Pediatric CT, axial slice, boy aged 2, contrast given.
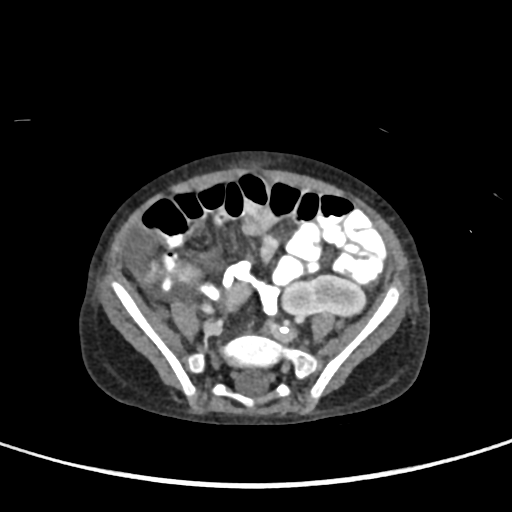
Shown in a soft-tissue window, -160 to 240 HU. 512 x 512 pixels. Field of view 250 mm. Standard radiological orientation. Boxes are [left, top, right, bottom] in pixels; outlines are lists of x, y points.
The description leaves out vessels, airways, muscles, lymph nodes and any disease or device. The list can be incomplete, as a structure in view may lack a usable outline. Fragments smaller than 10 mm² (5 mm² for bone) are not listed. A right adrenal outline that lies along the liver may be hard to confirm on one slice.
Anatomy:
Small bowel: outline 244,172 259,174 269,185 280,180 305,190 349,198 383,239 386,258 380,274 370,283 361,285 332,270 330,265 336,250 326,245 317,272 302,275 281,289 275,315 263,311 257,291 242,280 234,281 217,301 179,283 166,292 145,287 142,279 146,268 164,247 152,232 140,224 142,211 169,194 200,189; area 52.8 cm²
Large bowel: outline 239,282 247,284 251,288 251,292 246,301 238,310 234,312 229,312 225,306 225,298 231,288 236,283; area 1.3 cm²
Left kidney: outline 321,275 340,277 360,288 365,295 363,308 351,316 343,316 326,310 298,315 289,313 283,308 281,303 282,293 290,284 309,281; area 6.5 cm²
Bone: outline 114,282 119,284 126,291 147,323 179,362 191,385 194,388 194,391 191,394 187,394 185,392 181,382 166,357 126,309 114,289; [189, 354, 203, 371]; outline 219,384 222,385 225,390 230,394 238,394 246,398 249,398 252,401 251,404 246,404 231,395 222,395 215,393 213,390; outline 244,336 266,338 275,342 283,349 303,352 315,361 315,368 302,377 299,377 296,374 297,367 294,361 281,351 275,361 264,365 241,362 233,355 229,355 225,349 232,341; [277, 384, 288, 395]; outline 392,288 394,288 398,294 395,304 384,318 349,353 333,373 319,395 314,397 311,391 326,366 342,352 367,325 383,302 389,290
Body surface (skin): outline 238,150 285,152 334,166 372,188 406,225 417,248 427,283 429,335 417,376 394,399 366,411 305,423 212,425 165,417 123,403 103,391 90,376 80,351 78,319 92,255 108,221 135,192 165,172 198,158